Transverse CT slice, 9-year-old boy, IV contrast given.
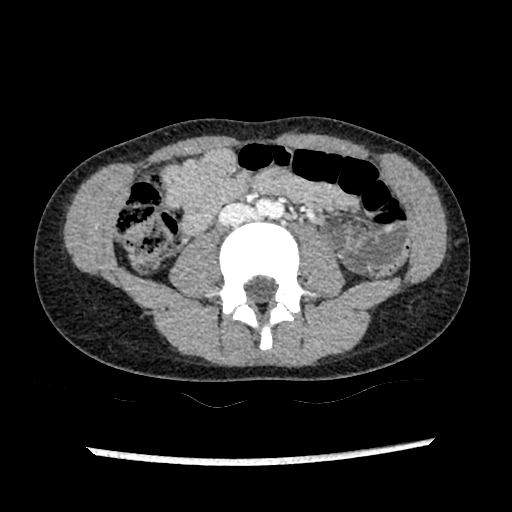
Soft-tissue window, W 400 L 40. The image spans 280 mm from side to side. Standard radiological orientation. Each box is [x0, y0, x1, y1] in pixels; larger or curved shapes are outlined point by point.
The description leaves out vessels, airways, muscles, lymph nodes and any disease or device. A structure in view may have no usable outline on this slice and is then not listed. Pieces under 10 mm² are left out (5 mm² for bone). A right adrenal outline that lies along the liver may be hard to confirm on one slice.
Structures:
The large intestine is at outline 153,172 159,174 162,179 161,201 169,209 179,213 179,235 173,250 158,270 146,275 137,272 130,265 124,250 115,238 114,224 132,185 139,178; outline 408,240 411,240 412,248 408,257 401,267 393,274 387,277 376,277 374,274 394,260 400,254; 15.1 cm². Small intestine: outline 249,142 274,142 330,151 373,162 407,216 407,238 397,255 371,273 352,271 342,263 318,229 332,220 348,220 351,217 348,213 318,212 305,204 293,205 281,194 268,196 251,189 224,205 204,232 185,234 181,230 181,212 163,199 164,179 160,171 170,162 180,163 215,148; 51.6 cm². The bones are at outline 259,221 279,226 293,238 299,258 296,281 304,293 299,297 299,310 290,313 292,320 272,324 270,317 278,303 275,299 278,284 270,276 252,276 243,284 243,290 245,303 253,311 257,322 253,326 234,319 233,311 224,313 219,293 225,282 219,258 221,247 232,232; [260, 326, 272, 349]. The skin surface is at outline 299,116 340,120 397,140 424,156 451,188 467,231 469,276 459,309 433,341 392,365 351,377 305,381 179,381 132,373 102,363 76,348 56,329 38,296 34,244 49,199 72,170 106,148 179,122 206,118 265,121.